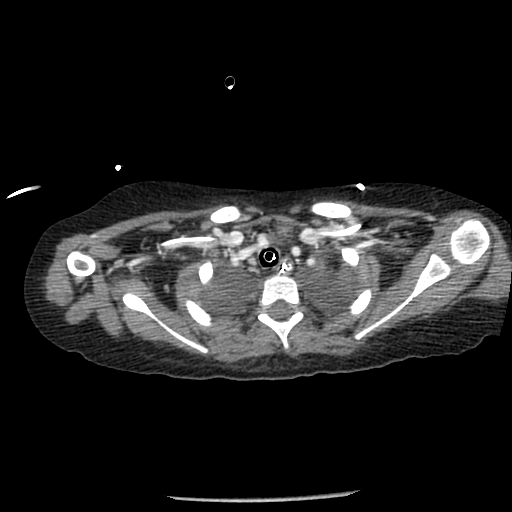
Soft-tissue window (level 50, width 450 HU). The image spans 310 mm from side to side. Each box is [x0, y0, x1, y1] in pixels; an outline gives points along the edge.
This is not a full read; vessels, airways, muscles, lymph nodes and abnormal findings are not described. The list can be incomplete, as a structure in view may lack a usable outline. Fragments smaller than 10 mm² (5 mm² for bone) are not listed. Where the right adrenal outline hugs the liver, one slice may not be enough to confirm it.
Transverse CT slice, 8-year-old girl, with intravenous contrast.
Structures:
Spinal canal: outline 279,299 287,302 291,308 290,316 284,319 278,319 272,316 270,313 270,307
Esophagus: [277, 257, 293, 274]
Bones: outline 73,251 87,255 93,260 95,267 90,274 86,276 77,276 68,269 67,257; outline 127,293 132,293 140,298 154,316 168,328 186,339 205,348 207,351 203,352 183,342 170,333 154,318 141,311 129,308 123,301 123,297; outline 188,300 197,304 209,316 209,325 202,325 192,317 186,305 186,302; [198, 262, 212, 283]; outline 227,206 233,206 239,213 238,217 227,222 214,222 211,219 211,215 220,208; outline 296,312 300,312 302,314 302,317 288,332 286,336 287,347 284,346 279,335 268,325 260,321 258,318 258,316 261,313 264,313 274,321 286,322; outline 277,275 285,276 294,281 297,289 297,303 290,303 283,298 278,298 266,306 261,302 265,282; outline 322,202 342,204 349,208 350,214 344,217 328,217 313,211 313,206 315,204; [342, 248, 358, 265]; outline 365,290 370,291 371,296 368,304 358,314 353,314 351,311 351,306 358,296; outline 433,254 439,257 449,267 449,273 442,279 434,282 416,296 414,296 389,318 372,328 358,339 356,338 355,336 357,334 391,313 408,298 414,290 420,274 428,264 430,257; outline 468,220 477,220 483,226 489,237 489,243 484,252 475,261 472,263 462,263 452,254 450,241 452,233
Skin surface: outline 151,180 252,190 406,182 432,186 478,202 510,225 510,298 501,323 493,334 460,353 405,359 362,371 320,373 289,379 185,379 99,365 56,345 39,331 24,300 26,268 39,239 52,225 85,210 117,188